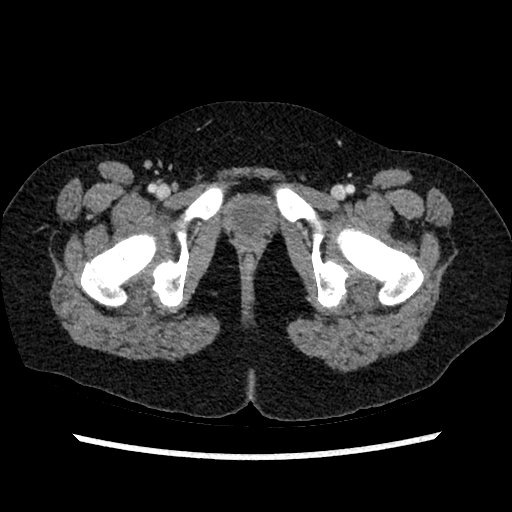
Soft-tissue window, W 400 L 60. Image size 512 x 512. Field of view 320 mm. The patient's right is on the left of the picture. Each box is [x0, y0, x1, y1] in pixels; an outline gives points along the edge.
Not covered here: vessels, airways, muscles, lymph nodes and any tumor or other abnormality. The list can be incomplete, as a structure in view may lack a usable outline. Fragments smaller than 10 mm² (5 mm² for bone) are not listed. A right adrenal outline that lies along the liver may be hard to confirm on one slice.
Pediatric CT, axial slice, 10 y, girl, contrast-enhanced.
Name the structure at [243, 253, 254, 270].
Rectum.
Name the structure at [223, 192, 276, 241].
Urinary bladder.
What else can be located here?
Right proximal femur: outline 142,232 147,232 155,237 156,249 151,259 121,284 120,289 127,295 127,300 116,307 96,301 82,287 80,278 84,266 92,258 129,236
Left proximal femur: outline 347,227 360,230 385,245 410,255 415,260 424,279 405,301 398,305 388,305 378,299 377,295 383,282 353,265 337,244 339,232
Other bones: outline 182,231 185,234 185,242 188,252 188,263 183,285 182,300 176,306 168,306 162,303 158,294 153,289 153,271 162,262 167,262 170,260 176,263 179,260 181,244 178,237 178,232; [184, 188, 222, 220]; outline 282,188 290,189 311,207 314,212 315,219 319,223 320,229 313,221 305,217 300,217 295,221 290,221 282,214 277,203 276,195 277,191; outline 317,233 322,235 318,247 321,261 323,263 332,261 341,266 347,272 347,277 344,281 344,287 346,290 345,293 336,305 329,307 322,305 317,299 317,284 311,261 314,235
Skin surface: outline 223,101 283,102 303,106 384,146 432,154 460,168 484,192 510,229 510,297 498,324 462,352 427,388 380,407 315,421 275,421 250,407 209,419 167,413 30,367 20,353 1,297 1,216 12,198 37,168 60,152 83,145 126,140 182,112